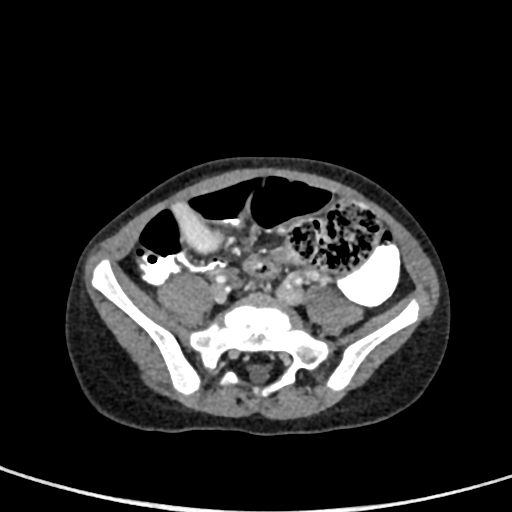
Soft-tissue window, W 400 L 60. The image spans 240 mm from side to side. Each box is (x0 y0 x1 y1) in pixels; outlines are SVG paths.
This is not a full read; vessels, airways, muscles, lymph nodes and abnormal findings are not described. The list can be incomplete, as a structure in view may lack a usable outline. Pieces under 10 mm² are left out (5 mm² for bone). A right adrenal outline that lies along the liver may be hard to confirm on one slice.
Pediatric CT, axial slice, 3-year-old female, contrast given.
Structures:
Small bowel: outline M180 202H183L205 224L216 226L225 233V243L219 252L211 255H201L192 247L184 236L180 220L172 208L173 205Z; area 3.2 cm². Large bowel at outline M162 209H169L174 213L183 238L189 246L187 261L191 265L203 266L211 256H219L228 261L227 266L210 269L204 273L182 271L159 286L143 281L134 265L132 251L143 225Z; outline M261 174L305 180L346 194L371 208L387 225L399 246V273L391 294L380 304L365 307L349 300L330 274L291 263H286L276 278L263 280L249 276L242 268L244 260L253 253L264 254L279 247L286 238L265 234L249 219L245 229L206 222L188 205L187 200Z; area 41.8 cm². Bone at outline M103 260L109 262L116 281L130 301L145 316L174 337L182 355L199 379L197 389L188 394L179 391L174 386L164 358L150 335L92 284L94 270Z; outline M244 305L275 308L284 313L291 330H301L327 346L326 356L311 369L298 368L291 383L265 395L262 392L278 382L293 363V356L289 352L228 348L219 355L213 368L206 366L201 352L191 345L190 336L207 330L214 324L220 329L224 328L225 315Z; (222 372 237 383); outline M412 300L418 305L416 320L392 333L371 349L360 362L344 387L339 390L331 388L327 383L341 363L345 350L358 340L371 334L398 316Z. Body surface (skin) at outline M240 156L307 158L362 174L401 202L431 241L449 290V337L439 368L427 388L396 415L363 427L303 435H252L228 430L156 433L125 427L107 419L84 396L72 370L64 333L68 292L84 248L115 216L165 180L205 162Z.